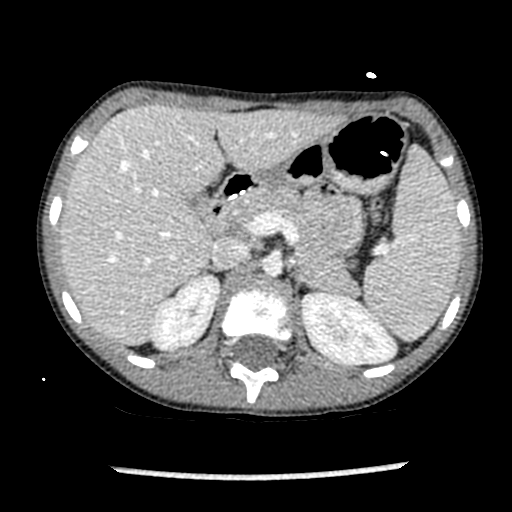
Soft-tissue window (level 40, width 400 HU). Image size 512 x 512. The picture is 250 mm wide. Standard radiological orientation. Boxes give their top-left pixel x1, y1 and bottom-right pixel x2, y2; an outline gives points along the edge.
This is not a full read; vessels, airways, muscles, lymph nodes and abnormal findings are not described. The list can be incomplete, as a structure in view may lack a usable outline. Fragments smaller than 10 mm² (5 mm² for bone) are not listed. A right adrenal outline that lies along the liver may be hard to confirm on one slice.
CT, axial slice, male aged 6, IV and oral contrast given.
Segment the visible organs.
The liver is at outline [143, 106, 212, 113, 311, 110, 347, 117, 318, 141, 302, 147, 268, 169, 247, 170, 235, 164, 228, 155, 224, 157, 224, 166, 204, 189, 204, 202, 212, 229, 205, 269, 155, 306, 151, 333, 144, 340, 126, 343, 103, 333, 79, 305, 64, 268, 61, 232, 68, 191, 100, 129, 115, 115]; 79.7 cm². Right kidney at outline [202, 274, 208, 274, 218, 285, 217, 299, 203, 332, 193, 343, 173, 348, 168, 348, 155, 341, 150, 334, 157, 309, 167, 302, 178, 289, 183, 288]; 7.8 cm². Pancreas: outline [282, 186, 297, 190, 317, 209, 342, 263, 361, 291, 359, 295, 320, 289, 302, 278, 300, 231, 292, 216, 280, 207, 269, 207, 239, 227, 234, 224, 231, 212, 239, 202]; 11.6 cm². Spinal canal: x1=233 y1=334 x2=274 y2=370. The stomach is at outline [370, 114, 392, 118, 400, 122, 405, 130, 404, 150, 399, 164, 377, 191, 350, 192, 323, 175, 302, 175, 298, 178, 287, 175, 286, 164, 294, 155, 323, 142, 354, 118]; 14.7 cm². The left kidney is at outline [312, 293, 346, 296, 358, 302, 398, 344, 395, 354, 380, 363, 354, 366, 318, 351, 308, 337, 302, 318, 302, 300]; 11.6 cm². Spleen: outline [413, 144, 427, 153, 447, 182, 455, 212, 458, 245, 455, 278, 445, 301, 433, 322, 408, 341, 388, 330, 371, 311, 364, 294, 364, 275, 368, 265, 386, 250, 392, 237, 401, 172]; 27.9 cm². Large intestine: x1=370 y1=195 x2=384 y2=225. Bones at x1=49 y1=197 x2=62 y2=224; x1=62 y1=292 x2=80 y2=322; x1=71 y1=136 x2=88 y2=154; x1=130 y1=357 x2=152 y2=366; x1=223 y1=291 x2=290 y2=339; outline [236, 363, 241, 364, 253, 372, 258, 372, 266, 367, 269, 367, 277, 373, 278, 377, 275, 380, 264, 381, 259, 389, 255, 400, 253, 402, 249, 402, 247, 400, 246, 385, 241, 379, 233, 377, 231, 375, 231, 369]; x1=367 y1=367 x2=390 y2=375; x1=441 y1=156 x2=452 y2=166; x1=442 y1=297 x2=459 y2=327; x1=457 y1=200 x2=470 y2=226. Skin surface: outline [138, 80, 254, 92, 395, 90, 413, 94, 429, 104, 446, 124, 465, 157, 477, 194, 482, 227, 482, 266, 477, 293, 463, 326, 444, 353, 410, 384, 379, 403, 352, 411, 305, 417, 195, 413, 171, 409, 131, 391, 92, 362, 63, 329, 44, 289, 36, 244, 38, 208, 52, 159, 71, 126, 103, 94, 120, 84].